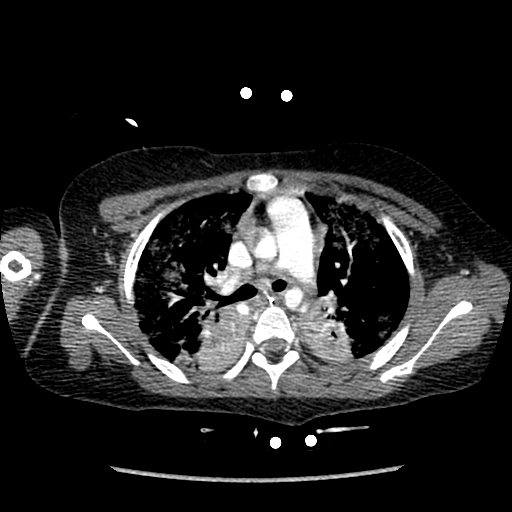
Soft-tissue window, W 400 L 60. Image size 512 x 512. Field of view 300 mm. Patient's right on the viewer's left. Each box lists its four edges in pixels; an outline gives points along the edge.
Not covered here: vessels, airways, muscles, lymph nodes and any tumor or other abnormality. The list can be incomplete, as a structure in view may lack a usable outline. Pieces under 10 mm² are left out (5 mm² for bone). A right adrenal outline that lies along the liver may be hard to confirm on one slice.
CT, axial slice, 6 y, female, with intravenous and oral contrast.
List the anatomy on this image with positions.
- Vertebral canal: left=264, top=339, right=284, bottom=357
- Right lung: outline (238, 192) (247, 193) (251, 199) (231, 229) (225, 266) (212, 275) (203, 275) (204, 283) (217, 297) (205, 297) (194, 307) (200, 327) (195, 349) (182, 349) (169, 359) (151, 344) (140, 327) (135, 285) (140, 278) (142, 253) (152, 244) (156, 226) (186, 202) (215, 193) with a hole (171, 271) (178, 275) (183, 286) (176, 291) (180, 298) (172, 304) (167, 297) (169, 288) (165, 278)
- Left lung: outline (308, 194) (328, 196) (339, 204) (368, 213) (384, 228) (407, 271) (409, 298) (402, 319) (379, 347) (364, 355) (356, 356) (352, 351) (352, 340) (337, 315) (335, 294) (332, 291) (320, 294) (318, 291) (317, 271) (328, 227) (308, 201)
- Heart: outline (271, 190) (291, 190) (302, 195) (321, 222) (324, 235) (321, 253) (316, 262) (304, 271) (290, 275) (261, 274) (251, 271) (240, 260) (236, 241) (240, 219) (256, 198)
- Esophagus: left=261, top=292, right=279, bottom=305
- Bone: left=1, top=251, right=31, bottom=281; outline (89, 313) (138, 362) (137, 364) (133, 363) (108, 336) (99, 331) (89, 330) (86, 328) (82, 323) (82, 318); outline (160, 214) (137, 261) (134, 276) (130, 286) (130, 292) (132, 297) (129, 298) (126, 296) (124, 290) (124, 272) (130, 250) (142, 231) (154, 218); outline (151, 354) (158, 359) (174, 365) (181, 372) (186, 382) (176, 381) (165, 374) (151, 360); outline (248, 342) (253, 347) (250, 356) (241, 369) (234, 376) (227, 377) (227, 373) (242, 358) (246, 350) (246, 344); left=248, top=175, right=276, bottom=191; outline (290, 351) (297, 352) (298, 357) (279, 375) (275, 387) (272, 388) (272, 380) (269, 374) (265, 369) (257, 365) (252, 360) (252, 356) (257, 352) (260, 353) (269, 364) (276, 365) (280, 363) (283, 360) (284, 356); left=253, top=308, right=293, bottom=343; outline (405, 328) (407, 332) (401, 345) (386, 362) (373, 369) (371, 366) (376, 354) (399, 332); outline (462, 301) (470, 303) (472, 307) (471, 309) (464, 314) (460, 314) (452, 318) (440, 328) (430, 344) (421, 352) (415, 360) (409, 373) (394, 375) (392, 377) (393, 378) (385, 381) (382, 381) (380, 379) (381, 375) (384, 372) (407, 362) (415, 356) (428, 342) (450, 310); outline (386, 217) (389, 219) (389, 222) (400, 231) (408, 243) (412, 256) (413, 272) (411, 272) (406, 266) (384, 224) (384, 219)
- Body surface (skin): outline (336, 142) (375, 144) (409, 156) (438, 176) (486, 222) (510, 239) (510, 299) (489, 359) (475, 382) (459, 391) (425, 397) (396, 407) (343, 413) (311, 425) (288, 426) (231, 413) (120, 409) (57, 395) (34, 380) (20, 354) (1, 300) (1, 217) (6, 212) (17, 207) (45, 212) (59, 234) (61, 227) (56, 209) (70, 183) (94, 162) (119, 151) (188, 145) (221, 153) (271, 152) (314, 148)